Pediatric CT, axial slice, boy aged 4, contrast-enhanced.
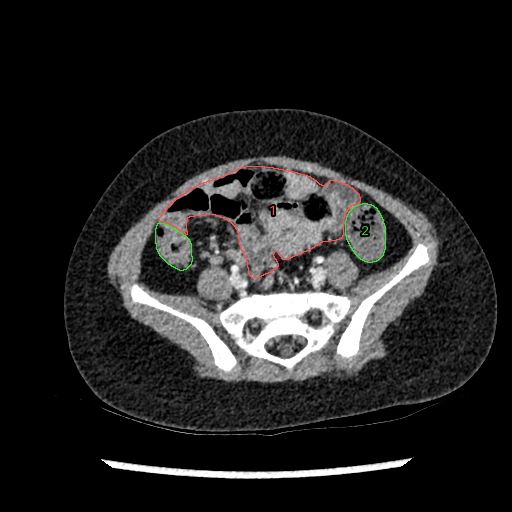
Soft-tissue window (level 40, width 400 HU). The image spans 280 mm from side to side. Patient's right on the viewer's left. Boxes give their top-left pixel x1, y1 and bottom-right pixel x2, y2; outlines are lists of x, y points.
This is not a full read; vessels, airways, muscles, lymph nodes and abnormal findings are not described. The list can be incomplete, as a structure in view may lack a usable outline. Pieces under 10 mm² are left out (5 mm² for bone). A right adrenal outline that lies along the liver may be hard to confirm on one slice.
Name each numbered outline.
1: small intestine
2: large intestine
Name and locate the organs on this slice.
- Small intestine: outline [245, 166, 297, 172, 322, 185, 329, 180, 338, 181, 352, 187, 359, 194, 360, 201, 345, 213, 341, 238, 323, 241, 288, 259, 282, 259, 275, 251, 273, 255, 278, 266, 253, 278, 248, 273, 237, 230, 226, 219, 214, 214, 190, 216, 186, 221, 187, 234, 159, 221, 166, 207, 189, 189]
- Large intestine: x1=155 y1=222 x2=192 y2=270; x1=345 y1=203 x2=385 y2=262
- Bones: outline [134, 285, 139, 287, 150, 297, 157, 300, 161, 304, 184, 314, 203, 320, 228, 348, 235, 358, 235, 364, 229, 370, 224, 370, 216, 365, 208, 343, 199, 330, 188, 321, 162, 309, 144, 303, 135, 302, 131, 296, 131, 289]; outline [284, 293, 325, 293, 345, 297, 350, 303, 344, 316, 334, 323, 333, 332, 325, 343, 290, 368, 249, 353, 238, 344, 238, 338, 220, 320, 220, 315, 242, 298] with a hole [315, 309, 319, 309, 323, 315, 322, 324, 317, 328, 308, 325, 303, 317, 308, 310] with a hole [254, 317, 262, 322, 261, 331, 253, 336, 247, 330, 244, 336, 243, 325] with a hole [278, 334, 302, 335, 308, 343, 291, 358, 279, 358, 268, 353, 263, 346, 270, 337]; outline [419, 244, 426, 247, 428, 260, 405, 275, 373, 303, 361, 329, 357, 352, 349, 357, 338, 353, 337, 347, 340, 339, 360, 304, 366, 298, 381, 289, 401, 271]
- Skin surface: outline [268, 108, 307, 110, 347, 122, 388, 146, 444, 193, 473, 232, 493, 277, 497, 313, 489, 351, 473, 375, 447, 395, 343, 419, 253, 433, 186, 431, 157, 427, 133, 419, 93, 393, 80, 374, 69, 348, 64, 320, 64, 289, 77, 238, 112, 180, 154, 137, 211, 114]